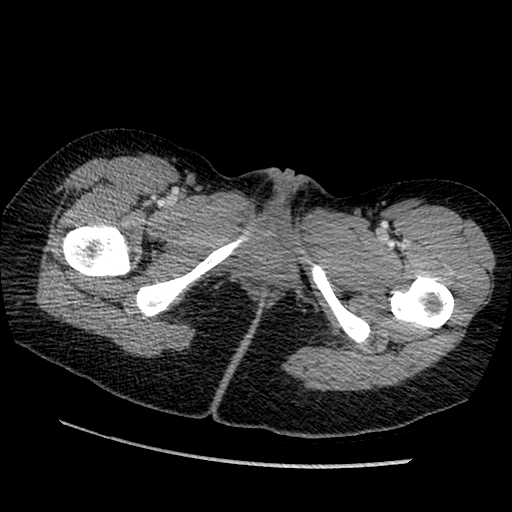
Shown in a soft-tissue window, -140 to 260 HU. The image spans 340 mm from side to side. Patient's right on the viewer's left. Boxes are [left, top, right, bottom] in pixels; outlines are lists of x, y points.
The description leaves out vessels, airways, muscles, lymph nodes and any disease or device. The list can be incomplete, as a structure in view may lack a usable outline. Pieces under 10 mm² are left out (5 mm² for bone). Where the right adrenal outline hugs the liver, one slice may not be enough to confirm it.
Transverse CT slice, 16-year-old girl, with intravenous contrast.
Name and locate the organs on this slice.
| Organ or tissue | Where |
|---|---|
| Upper right femur | outline 86,227 96,229 114,228 120,233 124,240 128,258 128,268 124,272 119,274 89,275 76,269 67,261 63,250 67,235 75,229 |
| Upper left femur | [391, 278, 453, 326] |
| Remaining bones | outline 233,242 238,243 226,257 191,281 165,308 153,315 147,315 140,309 136,297 141,288 181,277 189,273 215,250; outline 314,266 318,266 321,268 338,301 349,312 363,320 369,327 369,332 362,341 357,341 352,338 344,330 338,321 328,302 314,281 312,274 |
| Body surface (skin) | outline 108,128 129,128 155,134 199,154 228,175 261,168 297,172 337,196 351,196 385,184 416,179 458,182 484,195 510,223 510,296 491,354 471,392 457,405 399,429 353,437 298,439 256,429 229,427 209,419 169,415 130,403 23,347 12,332 1,296 1,215 23,183 51,155 81,136 |